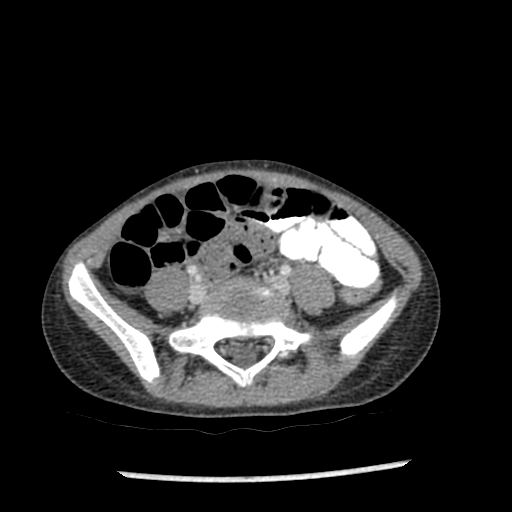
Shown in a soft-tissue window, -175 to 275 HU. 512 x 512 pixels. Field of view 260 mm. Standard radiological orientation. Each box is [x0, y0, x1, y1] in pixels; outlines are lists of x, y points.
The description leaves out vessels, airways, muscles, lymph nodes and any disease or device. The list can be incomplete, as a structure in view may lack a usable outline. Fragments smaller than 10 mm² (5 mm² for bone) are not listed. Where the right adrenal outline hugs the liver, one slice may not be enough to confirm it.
Pediatric CT, axial slice, 7-year-old girl, IV and oral contrast given.
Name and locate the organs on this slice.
| Structure | Location |
|---|---|
| Small intestine | outline 227,173 314,190 311,213 318,219 326,217 335,204 343,207 372,237 380,258 379,278 364,287 345,287 316,263 284,258 273,230 234,214 225,221 221,233 201,247 197,261 155,269 151,280 139,293 121,291 110,278 107,254 123,220 162,192; about 45.6 cm² on this slice |
| Large intestine | outline 234,216 245,218 271,231 275,235 276,246 268,255 232,274 221,279 212,279 204,271 201,261 202,250 209,242 218,238 224,232 227,222; [312, 193, 332, 217]; outline 379,280 381,280 381,286 378,292 368,301 360,304 350,305 342,300 340,293 342,290 366,289; about 10.2 cm² on this slice |
| Skeleton | outline 79,263 83,264 95,288 112,310 149,340 159,372 150,382 141,376 128,349 117,334 103,320 71,295 68,282 74,267; outline 207,315 217,315 224,320 247,325 253,322 264,324 272,320 280,321 288,328 301,334 308,334 309,338 295,349 287,349 284,355 281,355 280,350 252,377 250,383 240,385 202,355 180,351 170,343 172,333 195,326 with a hole 247,334 270,334 275,343 261,361 246,370 230,364 213,349 213,344 223,337; outline 391,298 395,300 395,306 378,332 366,345 355,354 347,355 343,353 340,345 343,338 354,328 374,314 |
| Outer skin contour | outline 246,160 282,162 319,176 382,211 419,244 437,279 439,321 431,346 416,369 396,389 375,401 281,417 190,418 161,415 98,399 74,385 50,353 41,318 46,284 65,248 123,202 178,171 201,164 |